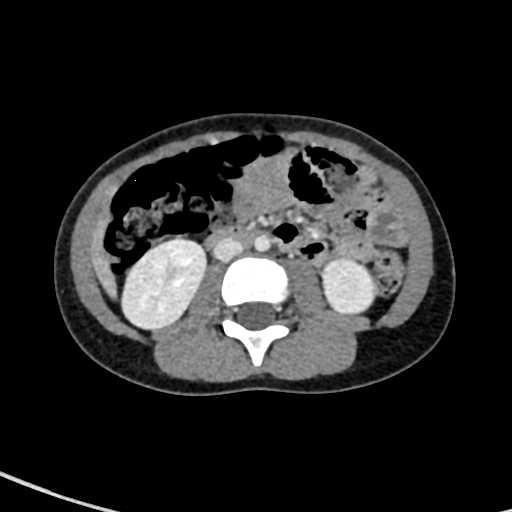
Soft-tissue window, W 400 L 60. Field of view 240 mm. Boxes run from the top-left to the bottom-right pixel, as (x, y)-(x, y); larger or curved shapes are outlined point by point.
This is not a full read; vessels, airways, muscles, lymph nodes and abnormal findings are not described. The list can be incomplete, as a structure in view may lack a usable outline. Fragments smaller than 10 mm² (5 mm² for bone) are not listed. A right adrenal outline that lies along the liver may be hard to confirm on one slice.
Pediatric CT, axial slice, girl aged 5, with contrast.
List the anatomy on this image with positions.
| Label | Position |
|---|---|
| Liver | outline (104, 211) (106, 211) (108, 215) (101, 236) (101, 246) (107, 266) (115, 282) (115, 299) (110, 298) (102, 286) (94, 270) (90, 256) (90, 246) (94, 227) (98, 217); 2.4 cm² |
| Large intestine | outline (260, 131) (284, 136) (287, 146) (275, 155) (261, 156) (242, 167) (227, 165) (221, 177) (231, 183) (233, 200) (213, 213) (207, 229) (198, 236) (174, 236) (153, 245) (119, 280) (110, 268) (103, 237) (110, 217) (111, 197) (127, 175) (157, 157); (372, 249)-(404, 297); 29.1 cm² |
| Right kidney | outline (177, 238) (195, 242) (205, 254) (205, 268) (197, 289) (175, 320) (157, 328) (140, 327) (126, 317) (122, 308) (126, 278) (146, 253); 12.0 cm² |
| Duodenum | outline (229, 225) (238, 226) (245, 230) (261, 229) (267, 231) (269, 234) (260, 234) (250, 240) (243, 240) (230, 236) (222, 237) (215, 243) (211, 250) (208, 250) (204, 242) (205, 240) (216, 230); 1.5 cm² |
| Small intestine | outline (302, 142) (324, 144) (370, 166) (379, 176) (403, 221) (407, 244) (403, 247) (381, 247) (369, 263) (335, 256) (319, 269) (312, 262) (280, 249) (271, 238) (271, 229) (280, 222) (309, 223) (310, 218) (297, 209) (271, 211) (255, 217) (244, 226) (236, 222) (224, 223) (208, 232) (214, 216) (235, 202) (234, 183) (223, 176) (226, 167) (246, 168); 32.7 cm² |
| Left kidney | (323, 258)-(374, 314); 5.0 cm² |
| Bones | outline (246, 258) (270, 260) (283, 269) (287, 282) (284, 297) (280, 301) (274, 303) (254, 300) (233, 305) (226, 303) (222, 296) (222, 286) (228, 269) (237, 260); outline (225, 320) (230, 320) (250, 331) (262, 330) (272, 325) (282, 325) (288, 329) (288, 332) (284, 336) (273, 339) (265, 349) (261, 363) (259, 365) (255, 365) (244, 343) (238, 338) (226, 334) (223, 326) (223, 322) |
| Skin surface | outline (242, 112) (306, 115) (346, 124) (389, 147) (419, 175) (447, 230) (454, 259) (455, 293) (443, 334) (417, 362) (376, 383) (338, 392) (245, 391) (179, 395) (150, 389) (110, 372) (89, 357) (74, 340) (58, 306) (53, 260) (62, 218) (79, 188) (110, 157) (155, 132) (196, 118) |